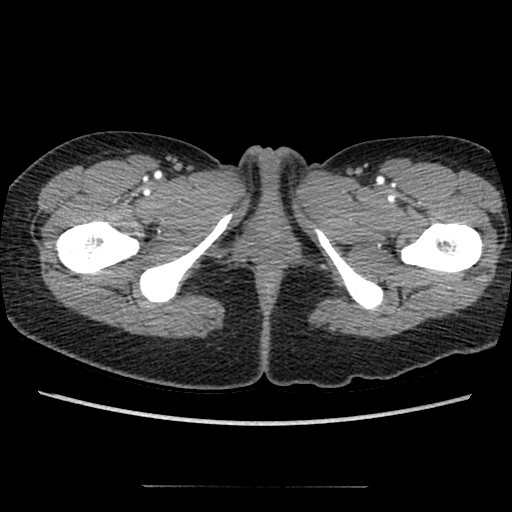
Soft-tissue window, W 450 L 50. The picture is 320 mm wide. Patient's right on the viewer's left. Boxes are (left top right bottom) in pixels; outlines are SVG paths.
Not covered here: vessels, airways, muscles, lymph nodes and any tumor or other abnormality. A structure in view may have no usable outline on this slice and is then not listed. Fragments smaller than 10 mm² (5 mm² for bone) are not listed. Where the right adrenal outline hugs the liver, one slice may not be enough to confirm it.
Axial CT, girl, 15 years old, IV and oral contrast given.
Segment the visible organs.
Upper right femur: outline M93 222H105L118 232L133 239L137 243V249L131 255L101 269L79 272L71 269L60 260L57 252L58 240L66 230Z
Upper left femur: outline M435 223L460 224L477 231L482 244L477 261L465 269L456 271L441 270L404 261L401 256L402 250L416 241L429 226Z
Remaining bones: outline M227 215H229L230 218L223 231L185 271L177 284L174 294L166 301L149 300L140 289V277L142 274L149 268L171 262L191 251L199 245L211 233L219 221Z; outline M318 231H320L327 238L339 256L357 274L364 279L374 283L380 288L382 292V298L374 308L368 309L362 306L350 294L338 269L320 243L317 233Z
Body surface (skin): outline M112 130L175 138L223 162H233L258 146L289 148L311 161H320L349 146L383 138L445 135L478 144L493 162L510 214V297L494 343L479 353L448 357L392 379H362L340 387L287 386L259 381L235 389H182L109 373L32 341L13 325L1 297V214L8 193L15 180L30 165L56 146L79 136Z